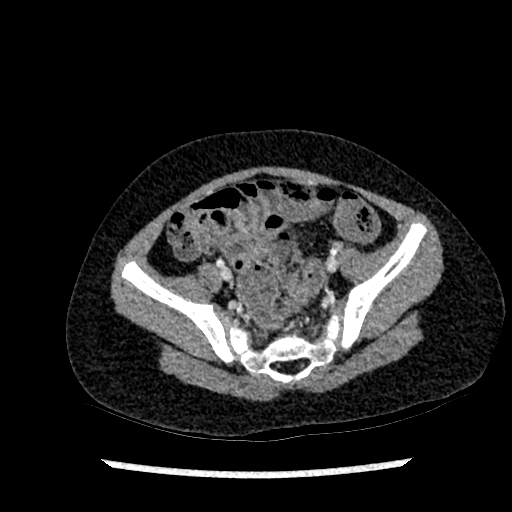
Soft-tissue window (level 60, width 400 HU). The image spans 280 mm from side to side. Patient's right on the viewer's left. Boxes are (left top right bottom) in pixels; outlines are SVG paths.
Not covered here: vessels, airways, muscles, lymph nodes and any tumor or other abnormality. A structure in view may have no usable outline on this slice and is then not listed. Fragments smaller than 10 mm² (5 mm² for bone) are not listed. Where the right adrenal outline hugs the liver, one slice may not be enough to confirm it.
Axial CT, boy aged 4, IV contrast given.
Anatomy:
| Label | Position |
|---|---|
| Large intestine | outline M178 207L184 208L190 213L200 234L201 252L196 259L188 262L180 261L175 257L165 232L166 224L171 212Z; outline M321 186L335 188L338 196L345 189L352 190L366 201L381 222L379 235L367 244L341 237L332 224L337 198L322 215L293 221L291 225L297 233L301 255L316 256L327 274L319 293L308 307L303 306L280 328L266 329L252 318L239 299L235 290L236 278L249 262L260 259L256 249L266 215L283 202L299 205L310 202Z |
| Small intestine | outline M252 180L307 184L314 188V193L304 203L284 200L263 216L255 256L236 273L220 252L212 258L202 251L201 231L187 204L229 184Z |
| Bones | outline M131 261H134L157 284L173 294L193 303L210 304L213 312L223 326L226 343L234 358L229 362L224 361L214 351L204 333L189 317L179 310L149 296L123 277L122 271L124 266Z; outline M333 316L337 317L339 328L336 337L332 340L335 350L331 359L322 365L314 366L306 376L299 379L293 378L284 382L274 379L269 374L249 370L230 342V329L236 328L245 333L247 348L254 353L260 354L272 343L286 337L295 336L315 345L322 343L327 338L328 326Z with a hole M302 356L311 357L312 362L294 377L280 374L268 367V364L276 359L283 360Z; outline M413 223H420L426 229L414 254L409 262L372 300L357 337L345 348L341 344L344 325L343 316L350 292L356 286L375 275L388 262Z |
| Skin surface | outline M280 128L331 134L372 150L426 187L465 227L489 260L504 303L497 338L482 372L472 384L453 395L388 415L233 438L156 429L99 404L84 390L72 369L66 344V319L80 267L107 211L145 167L182 144L224 132Z |